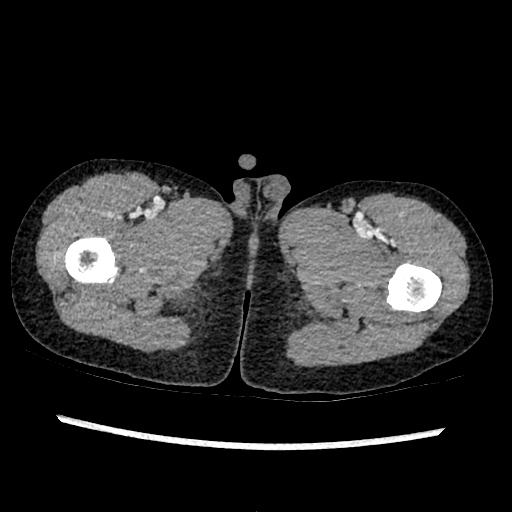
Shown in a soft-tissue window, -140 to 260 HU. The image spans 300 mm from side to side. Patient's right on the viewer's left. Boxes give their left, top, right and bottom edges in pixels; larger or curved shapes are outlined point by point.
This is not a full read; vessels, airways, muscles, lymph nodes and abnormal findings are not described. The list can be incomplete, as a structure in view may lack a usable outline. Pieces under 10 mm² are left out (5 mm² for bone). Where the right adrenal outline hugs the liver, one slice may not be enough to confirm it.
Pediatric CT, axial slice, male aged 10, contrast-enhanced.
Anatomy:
Gonads (testes) at left=233, top=180, right=250, bottom=202; left=263, top=175, right=289, bottom=200. Skeleton: left=65, top=237, right=117, bottom=283; left=386, top=263, right=441, bottom=312. The outer skin contour is at outline (101, 158) (141, 160) (171, 166) (223, 193) (234, 186) (232, 181) (241, 176) (248, 164) (260, 174) (284, 174) (291, 184) (289, 196) (295, 201) (338, 184) (358, 180) (388, 180) (429, 186) (446, 196) (462, 212) (483, 246) (493, 291) (489, 319) (478, 339) (450, 361) (404, 383) (349, 395) (270, 393) (252, 387) (236, 374) (207, 387) (162, 385) (60, 357) (41, 346) (27, 332) (16, 312) (12, 289) (14, 241) (29, 207) (58, 176) (82, 162).